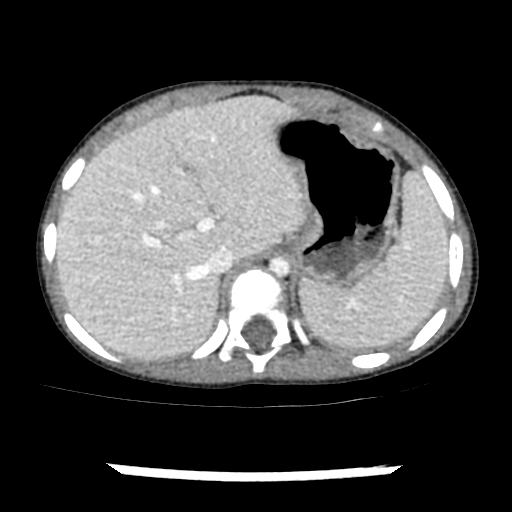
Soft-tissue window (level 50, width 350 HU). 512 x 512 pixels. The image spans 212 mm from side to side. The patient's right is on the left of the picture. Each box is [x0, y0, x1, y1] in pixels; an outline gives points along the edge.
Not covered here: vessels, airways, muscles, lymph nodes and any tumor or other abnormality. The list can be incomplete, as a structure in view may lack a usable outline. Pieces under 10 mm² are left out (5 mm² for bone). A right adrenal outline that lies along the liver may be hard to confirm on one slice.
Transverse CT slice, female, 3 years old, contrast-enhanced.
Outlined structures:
| Label | Position |
|---|---|
| Vertebral canal | [241, 314, 276, 350] |
| Liver | outline 254,94 281,100 305,112 278,121 273,137 281,155 297,172 309,211 306,222 288,238 239,259 226,269 218,284 213,324 198,346 157,362 136,361 113,351 77,320 60,285 58,222 64,202 92,158 131,130 173,110 |
| Spleen | outline 410,170 417,170 423,176 445,220 447,268 441,295 425,322 392,345 370,350 333,347 316,337 306,324 299,301 299,282 307,276 345,287 363,280 372,272 398,241 404,218 403,179 |
| Stomach | outline 301,117 329,118 386,148 399,166 397,210 385,252 368,272 352,281 332,282 314,277 298,264 293,254 294,243 312,223 312,213 298,170 276,141 276,128 282,122 |
| Bone | [44, 224, 56, 259]; [62, 159, 84, 189]; outline 67,314 72,316 88,334 114,359 109,359 96,353 81,342 68,327 64,318; outline 250,270 260,270 278,284 279,292 273,308 285,316 289,340 265,362 261,371 255,371 248,355 261,356 270,352 274,348 272,343 277,335 275,322 264,313 257,312 252,314 240,329 240,335 247,347 233,346 228,352 228,359 223,360 220,353 224,346 224,339 203,357 194,357 194,353 216,330 218,323 221,320 228,322 233,309 234,284 240,276; [295, 322, 306, 342]; [352, 353, 388, 367]; [411, 309, 445, 349]; outline 425,166 437,175 447,190 453,207 452,217 449,217 440,207 424,175 423,168; [449, 234, 463, 285] |
| Body surface (skin) | outline 198,80 301,80 335,86 391,114 433,152 465,204 475,233 479,262 472,305 460,327 446,342 406,367 361,381 333,385 191,389 149,383 112,372 89,360 67,340 47,308 36,263 38,223 57,172 79,141 117,107 152,90 |